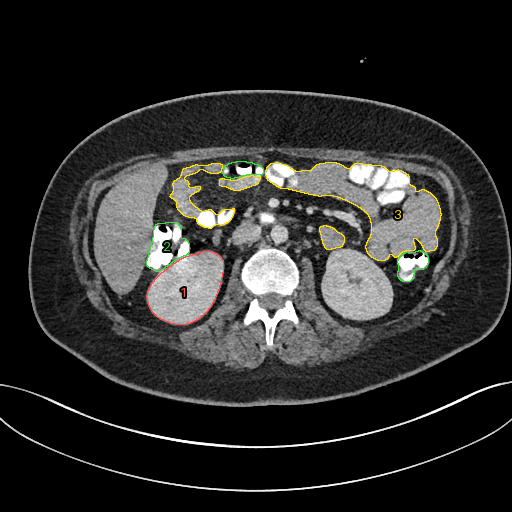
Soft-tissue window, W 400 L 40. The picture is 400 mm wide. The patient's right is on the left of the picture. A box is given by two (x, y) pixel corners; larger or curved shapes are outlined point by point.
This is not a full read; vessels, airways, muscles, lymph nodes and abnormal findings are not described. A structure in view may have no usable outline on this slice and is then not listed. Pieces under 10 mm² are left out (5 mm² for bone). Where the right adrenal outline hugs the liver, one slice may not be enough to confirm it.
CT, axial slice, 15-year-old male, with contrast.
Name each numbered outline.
1: right kidney
2: large intestine
3: small intestine
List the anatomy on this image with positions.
Spinal canal: outline (268, 293) (275, 293) (282, 297) (281, 303) (276, 309) (266, 307) (262, 303) (262, 296)
Liver: outline (155, 163) (165, 166) (167, 176) (155, 197) (149, 247) (135, 284) (128, 292) (119, 294) (105, 278) (94, 253) (98, 208) (113, 186)
Duodenum: outline (263, 212) (269, 212) (294, 218) (298, 220) (298, 222) (291, 224) (282, 222) (241, 222) (241, 220) (244, 218)
Small intestine: outline (211, 163) (222, 164) (221, 171) (218, 173) (210, 173) (200, 169) (184, 178) (188, 181) (188, 185) (190, 187) (200, 186) (200, 189) (189, 197) (190, 201) (200, 210) (204, 211) (211, 209) (218, 214) (224, 209) (234, 208) (233, 215) (228, 222) (221, 225) (216, 224) (211, 228) (208, 228) (198, 224) (195, 218) (183, 215) (177, 209) (176, 202) (169, 196) (173, 190) (172, 183) (180, 176) (183, 168) (195, 164) (207, 165); outline (250, 175) (260, 176) (260, 179) (257, 184) (240, 190) (233, 190) (225, 186) (219, 185) (220, 178) (236, 180); outline (325, 162) (336, 162) (347, 168) (354, 163) (381, 165) (389, 171) (398, 169) (408, 174) (409, 183) (416, 191) (424, 189) (438, 202) (441, 215) (435, 231) (436, 248) (425, 251) (414, 238) (414, 250) (377, 260) (365, 248) (371, 223) (362, 209) (336, 196) (318, 196) (280, 188) (265, 175) (270, 163) (281, 163) (300, 171); outline (323, 225) (334, 228) (344, 236) (344, 242) (342, 246) (331, 249) (326, 249) (324, 247) (319, 231) (319, 227)
Large intestine: outline (165, 222) (178, 223) (181, 228) (181, 237) (185, 238) (189, 243) (189, 252) (186, 255) (176, 259) (163, 269) (155, 271) (146, 265) (146, 260) (152, 241) (154, 226) (157, 223); outline (236, 161) (246, 161) (258, 164) (263, 168) (263, 173) (247, 174) (234, 178) (224, 176) (222, 173) (224, 166) (228, 163); outline (418, 250) (424, 252) (427, 255) (427, 265) (423, 269) (416, 269) (410, 281) (400, 280) (397, 276) (398, 258) (404, 252) (414, 252)
Right kidney: outline (202, 251) (214, 252) (223, 260) (221, 282) (211, 306) (203, 315) (190, 323) (175, 324) (160, 319) (151, 311) (147, 302) (146, 295) (151, 283) (179, 259)
Left kidney: outline (337, 249) (351, 249) (362, 253) (386, 276) (392, 289) (392, 301) (383, 315) (373, 319) (352, 320) (340, 315) (325, 302) (321, 282) (328, 257)
Skeleton: outline (263, 249) (279, 250) (286, 254) (294, 263) (297, 270) (297, 284) (290, 294) (282, 294) (274, 290) (256, 294) (244, 283) (242, 279) (244, 266) (255, 254); outline (254, 299) (257, 300) (258, 305) (267, 312) (269, 318) (272, 318) (279, 309) (285, 306) (285, 303) (287, 301) (290, 301) (293, 306) (297, 322) (295, 323) (292, 320) (284, 318) (279, 320) (275, 326) (273, 338) (271, 344) (269, 345) (266, 341) (265, 324) (261, 319) (253, 320) (248, 324) (244, 322) (250, 303)
Outer skin contour: outline (228, 90) (291, 90) (374, 100) (426, 116) (462, 139) (488, 171) (510, 231) (510, 297) (495, 326) (471, 347) (415, 375) (351, 397) (307, 405) (218, 407) (166, 399) (110, 381) (57, 345) (43, 330) (34, 313) (28, 262) (40, 205) (63, 160) (87, 136) (124, 114) (175, 98)